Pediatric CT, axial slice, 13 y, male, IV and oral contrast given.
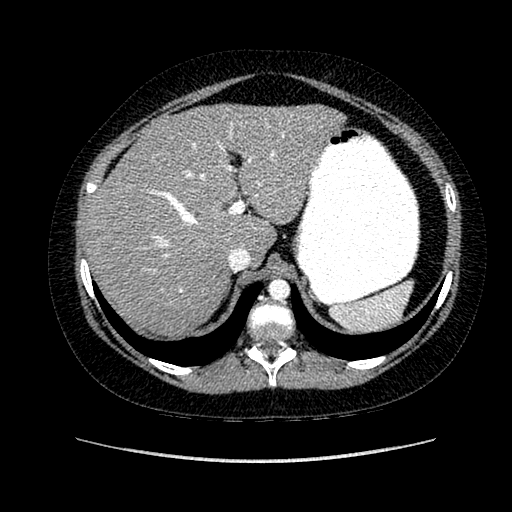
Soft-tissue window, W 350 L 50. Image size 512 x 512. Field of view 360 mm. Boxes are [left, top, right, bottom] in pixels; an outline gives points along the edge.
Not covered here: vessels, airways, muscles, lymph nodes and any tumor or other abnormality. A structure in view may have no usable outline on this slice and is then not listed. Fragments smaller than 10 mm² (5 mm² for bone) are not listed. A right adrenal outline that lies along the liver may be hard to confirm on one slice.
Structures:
Liver at outline 217,103 262,106 317,103 335,108 347,116 327,134 318,148 307,171 299,212 293,220 275,226 277,236 260,266 234,272 218,307 193,330 176,337 161,337 130,321 102,288 84,248 84,215 92,197 152,123 182,110; 190.5 cm². Right lung at outline 257,283 261,285 261,288 234,342 219,356 202,365 177,365 139,351 109,321 97,296 99,294 102,297 136,336 151,342 179,342 189,338 201,338 219,328 233,313 242,293; 17.6 cm². The spinal canal is at [260, 338, 281, 355]. The stomach is at outline 352,126 374,134 410,181 420,213 419,244 410,270 398,282 358,299 326,305 314,294 298,267 291,243 306,207 310,177 326,140 336,130; 82.9 cm². Left lung: outline 294,289 307,313 319,325 343,336 365,336 392,330 411,320 431,300 434,303 421,326 406,341 394,349 374,357 344,359 320,350 302,332 292,307 292,291; 15.6 cm². Spleen: outline 408,279 413,279 413,288 402,317 395,323 373,331 354,332 340,325 329,314 331,306 369,298; 12.5 cm². The bones are at outline 82,260 84,260 88,266 93,293 93,295 91,296 88,293 81,277 80,265; [87, 183, 96, 192]; outline 151,359 164,362 167,364 172,364 181,368 188,368 190,371 182,375 170,373 154,365 150,361; outline 254,346 262,353 263,359 269,364 274,363 279,357 280,353 288,348 295,351 294,357 282,364 278,368 275,373 274,385 270,383 270,376 265,368 259,362 252,359 249,356 248,350; [252, 305, 291, 324]; outline 379,357 383,357 381,362 370,368 359,369 348,365 350,362 358,360 368,360; outline 450,272 451,281 449,289 443,301 437,307 436,305 438,297 446,276; [445, 185, 455, 210]. Skin surface: outline 239,49 324,52 355,60 376,70 401,87 430,116 457,152 473,182 483,213 487,246 479,305 468,334 451,362 435,379 408,397 372,411 323,419 216,421 164,415 129,403 105,389 82,367 62,332 48,283 48,240 58,194 76,156 112,113 158,73 197,56.